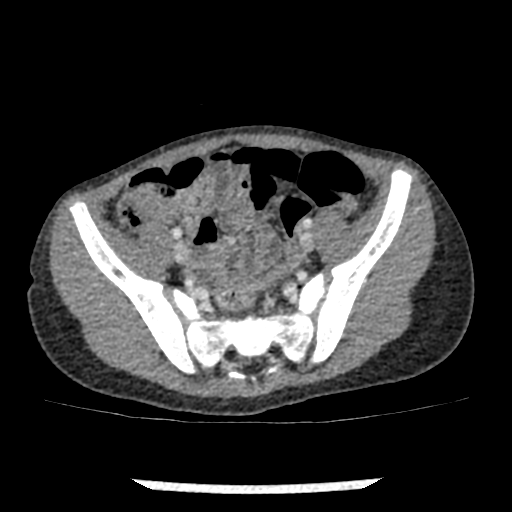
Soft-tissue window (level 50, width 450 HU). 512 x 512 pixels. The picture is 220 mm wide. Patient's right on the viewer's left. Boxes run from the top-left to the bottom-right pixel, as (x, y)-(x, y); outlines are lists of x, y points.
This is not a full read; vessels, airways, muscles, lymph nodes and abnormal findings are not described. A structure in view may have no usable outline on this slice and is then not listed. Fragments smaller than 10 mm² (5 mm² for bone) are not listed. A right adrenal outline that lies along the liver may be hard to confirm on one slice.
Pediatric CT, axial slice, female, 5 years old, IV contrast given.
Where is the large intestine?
Outline (192, 154) (198, 154) (203, 159) (205, 168) (195, 182) (176, 194) (164, 219) (139, 232) (124, 226) (118, 214) (117, 203) (125, 181) (148, 167); outline (291, 194) (306, 198) (315, 209) (312, 214) (299, 224) (297, 229) (297, 263) (277, 282) (262, 291) (253, 293) (250, 290) (250, 285) (262, 275) (279, 265) (286, 256) (286, 243) (282, 226) (276, 212) (276, 205) (281, 199); outline (272, 147) (288, 148) (299, 154) (337, 150) (350, 158) (360, 168) (366, 181) (354, 212) (345, 217) (335, 209) (322, 208) (295, 185) (255, 166) (253, 157) (260, 151).
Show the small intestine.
Outline (238, 145) (261, 146) (250, 158) (252, 165) (263, 174) (297, 190) (279, 198) (274, 206) (284, 246) (282, 258) (247, 285) (233, 285) (215, 292) (197, 283) (184, 229) (168, 223) (168, 218) (178, 195) (198, 182) (206, 172) (206, 154) with a hole (248, 224) (260, 230) (257, 248) (251, 247) (253, 236) (241, 231).
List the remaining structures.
- Rectum: outline (230, 289) (243, 289) (249, 292) (251, 302) (247, 308) (238, 311) (231, 311) (225, 309) (222, 306) (220, 303) (220, 296) (223, 292)
- Bones: outline (76, 202) (85, 204) (101, 236) (131, 271) (162, 285) (162, 293) (181, 322) (184, 336) (191, 321) (176, 305) (174, 290) (193, 298) (198, 321) (237, 322) (249, 317) (269, 319) (298, 313) (302, 289) (321, 274) (324, 292) (315, 308) (306, 315) (313, 331) (302, 357) (299, 360) (289, 358) (283, 346) (274, 340) (262, 353) (253, 355) (240, 353) (231, 343) (219, 352) (220, 357) (215, 363) (205, 366) (189, 347) (187, 353) (194, 371) (181, 370) (158, 345) (131, 300) (94, 263) (70, 210); outline (396, 170) (402, 170) (411, 176) (398, 229) (390, 244) (366, 274) (335, 347) (326, 358) (315, 362) (312, 358) (317, 343) (317, 319) (333, 279) (331, 270) (357, 255) (375, 231) (390, 191) (392, 173)
- Skin surface: outline (245, 126) (296, 128) (345, 144) (394, 152) (410, 159) (427, 173) (460, 225) (473, 270) (471, 314) (457, 345) (439, 363) (412, 377) (248, 416) (165, 411) (102, 395) (70, 379) (43, 351) (28, 309) (32, 251) (55, 203) (77, 184) (137, 160) (162, 146) (211, 130)